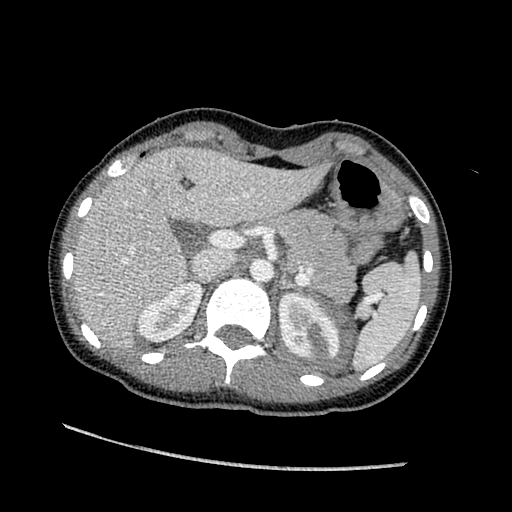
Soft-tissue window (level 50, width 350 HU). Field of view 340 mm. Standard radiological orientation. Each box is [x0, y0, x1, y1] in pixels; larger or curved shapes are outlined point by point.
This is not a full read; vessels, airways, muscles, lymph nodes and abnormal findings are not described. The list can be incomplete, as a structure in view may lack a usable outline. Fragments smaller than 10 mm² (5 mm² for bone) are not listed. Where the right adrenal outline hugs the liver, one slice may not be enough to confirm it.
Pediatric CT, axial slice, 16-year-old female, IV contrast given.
On this slice:
Spinal canal: [218, 324, 251, 347]
Liver: outline 175,146 213,150 249,164 282,170 302,170 330,161 333,164 306,199 265,219 223,227 184,218 173,219 171,230 188,260 187,277 141,309 134,321 131,347 118,349 104,342 92,330 79,308 73,279 79,236 95,200 109,184 148,156; 102.7 cm²
Gallbladder: [172, 220, 210, 255]; 4.1 cm²
Spleen: outline 411,250 417,253 421,278 418,304 411,324 383,358 357,372 353,368 356,344 363,326 371,319 364,320 356,313 356,307 366,295 362,278 386,262 403,264 406,253; 23.0 cm²
Stomach: outline 345,157 355,158 369,165 397,192 405,207 405,216 398,226 383,231 354,231 342,223 333,202 332,176 337,161; 18.1 cm²
Pancreas: outline 301,208 318,210 331,216 347,242 345,255 356,268 356,290 344,303 335,303 316,289 312,283 314,272 310,269 290,271 287,241 275,227 260,223; 21.5 cm²
Small intestine: [349, 233, 385, 264]; 3.4 cm²
Right kidney: [137, 282, 201, 342]; 10.9 cm²
Left kidney: outline 287,293 302,294 311,298 331,321 339,341 338,351 333,357 309,359 293,354 286,347 280,328 279,303 280,299; 13.6 cm²
Bones: [63, 253, 73, 278]; [78, 197, 91, 216]; outline 83,324 85,324 96,336 100,343 99,347 96,347 91,344 82,333 81,326; [108, 160, 125, 176]; [142, 352, 163, 364]; outline 233,279 242,279 259,287 267,297 270,315 268,326 259,339 247,328 235,323 224,324 213,333 232,350 252,345 259,346 264,352 249,359 239,359 232,366 227,383 225,380 226,363 220,355 212,352 206,345 196,344 192,347 185,345 200,342 206,337 208,333 207,305 217,288; [300, 375, 323, 386]; [360, 363, 384, 380]; [410, 197, 429, 222]; [413, 305, 426, 330]; [423, 251, 432, 271]
Skin surface: outline 203,107 228,110 271,126 319,120 341,120 364,126 394,145 428,187 443,218 449,242 449,299 439,331 423,362 400,388 385,399 354,411 337,410 289,418 229,409 184,409 134,395 114,380 83,365 65,345 54,318 48,285 50,241 64,203 79,181 128,135 167,114